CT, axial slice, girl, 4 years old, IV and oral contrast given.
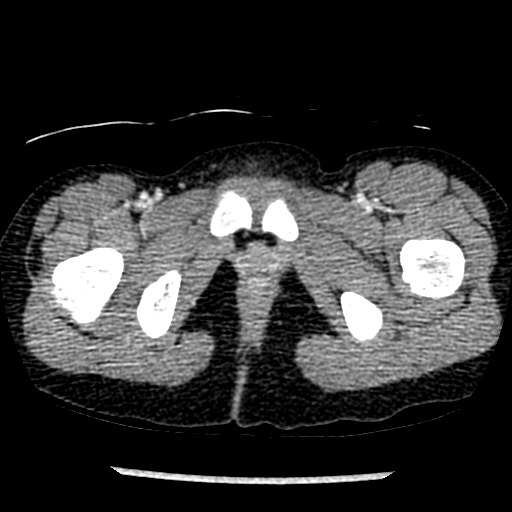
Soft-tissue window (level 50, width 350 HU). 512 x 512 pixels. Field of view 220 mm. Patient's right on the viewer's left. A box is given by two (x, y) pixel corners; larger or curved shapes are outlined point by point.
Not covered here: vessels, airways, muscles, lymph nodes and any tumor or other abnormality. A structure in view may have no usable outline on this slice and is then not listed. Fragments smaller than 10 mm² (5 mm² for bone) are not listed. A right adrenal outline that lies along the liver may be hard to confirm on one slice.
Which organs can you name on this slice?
Upper right femur and upper left femur.
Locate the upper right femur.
Outline (99, 246) (111, 246) (123, 255) (125, 259) (123, 275) (96, 319) (87, 324) (76, 323) (52, 298) (50, 277) (56, 265) (63, 259).
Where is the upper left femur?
Outline (410, 240) (447, 240) (461, 250) (464, 261) (463, 275) (458, 287) (452, 293) (446, 296) (432, 297) (417, 294) (410, 289) (410, 284) (403, 278) (403, 269) (400, 263) (402, 247).
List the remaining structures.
- Remaining bones: (136, 271)-(180, 337); (211, 192)-(251, 236); (262, 200)-(298, 240); (341, 292)-(382, 340)
- Body surface (skin): outline (264, 140) (293, 144) (328, 164) (339, 163) (371, 148) (428, 146) (461, 158) (491, 183) (510, 209) (510, 304) (488, 361) (472, 389) (455, 401) (416, 407) (378, 422) (339, 423) (303, 429) (170, 427) (95, 413) (43, 391) (23, 361) (1, 303) (4, 299) (0, 272) (1, 229) (30, 193) (50, 177) (78, 166) (120, 164) (164, 172) (215, 148)